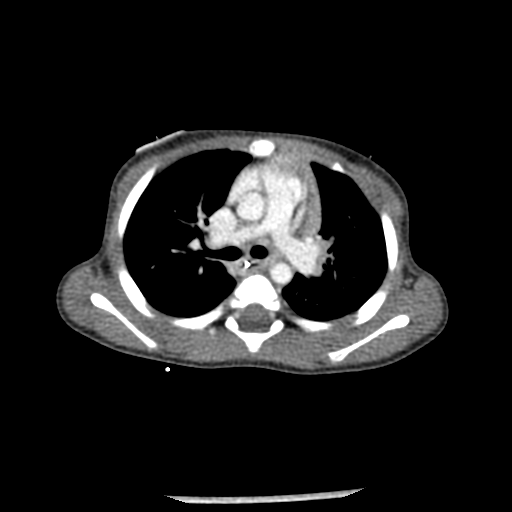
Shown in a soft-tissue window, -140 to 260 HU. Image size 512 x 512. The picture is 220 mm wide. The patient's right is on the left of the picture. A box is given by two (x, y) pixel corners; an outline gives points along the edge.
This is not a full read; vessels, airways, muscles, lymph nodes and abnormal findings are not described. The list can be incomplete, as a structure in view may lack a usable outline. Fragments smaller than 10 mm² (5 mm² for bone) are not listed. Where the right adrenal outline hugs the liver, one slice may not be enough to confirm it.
Pediatric CT, axial slice, male under 2 years old, contrast-enhanced.
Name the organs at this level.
Right lung, esophagus, spinal canal, thymus and left lung.
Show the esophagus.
At (234, 257)-(263, 275).
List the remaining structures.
Right lung: outline (220, 150) (242, 154) (245, 162) (233, 176) (218, 207) (209, 214) (197, 208) (194, 224) (198, 232) (178, 251) (201, 262) (220, 264) (233, 285) (222, 299) (205, 311) (169, 313) (148, 299) (128, 267) (125, 254) (128, 225) (140, 198) (161, 174) (185, 158)
Spinal canal: (239, 304)-(270, 332)
Thymus: outline (275, 154) (287, 154) (298, 157) (303, 160) (309, 167) (315, 182) (320, 206) (320, 223) (317, 229) (312, 225) (310, 221) (310, 190) (309, 183) (305, 174) (298, 166) (289, 161) (282, 159) (268, 159)
Left lung: outline (317, 165) (342, 174) (355, 184) (377, 215) (385, 244) (386, 267) (375, 290) (355, 309) (328, 319) (313, 319) (298, 313) (283, 294) (284, 288) (297, 275) (307, 279) (321, 278) (334, 258) (333, 241) (322, 233) (322, 200) (314, 171)
Bones: outline (93, 293) (98, 293) (103, 296) (140, 332) (153, 341) (155, 343) (155, 346) (148, 346) (114, 314) (94, 305) (90, 298); outline (152, 168) (153, 173) (135, 202) (129, 214) (124, 229) (120, 235) (118, 232) (118, 221) (122, 207) (134, 186); outline (121, 270) (124, 270) (128, 274) (138, 288) (145, 301) (145, 306) (151, 314) (150, 316) (145, 315) (138, 310) (126, 295) (119, 278) (119, 273); (174, 307)-(220, 329); outline (229, 317) (232, 317) (234, 319) (237, 324) (237, 329) (245, 333) (266, 333) (270, 330) (272, 324) (277, 320) (279, 320) (283, 325) (279, 331) (265, 339) (256, 351) (250, 351) (246, 343) (226, 326) (226, 321); (230, 276)-(279, 310); (251, 140)-(273, 154); (298, 320)-(329, 331); outline (398, 315) (406, 315) (408, 317) (409, 320) (404, 326) (389, 329) (378, 334) (370, 340) (348, 352) (340, 360) (333, 360) (330, 357) (329, 354) (331, 352) (336, 352) (362, 340); (332, 163)-(342, 171); (355, 291)-(385, 324); (382, 214)-(397, 269)
Skin surface: outline (188, 130) (261, 130) (303, 134) (350, 148) (378, 164) (401, 189) (407, 204) (411, 250) (445, 297) (447, 315) (440, 331) (416, 351) (381, 367) (302, 375) (246, 366) (208, 369) (164, 363) (117, 351) (71, 327) (60, 311) (58, 290) (64, 277) (100, 243) (110, 192) (118, 172) (145, 144)